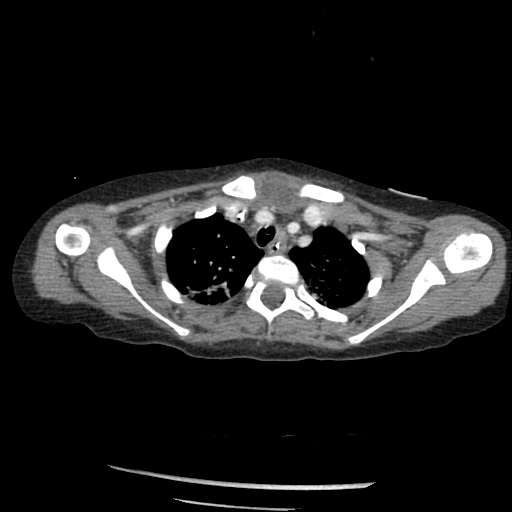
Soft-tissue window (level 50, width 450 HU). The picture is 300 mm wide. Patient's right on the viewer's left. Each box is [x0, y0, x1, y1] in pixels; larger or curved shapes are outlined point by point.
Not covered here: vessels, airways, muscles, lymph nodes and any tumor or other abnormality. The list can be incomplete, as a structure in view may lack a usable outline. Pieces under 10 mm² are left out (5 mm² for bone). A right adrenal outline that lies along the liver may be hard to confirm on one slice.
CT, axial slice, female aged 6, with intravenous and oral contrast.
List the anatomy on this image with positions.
- Right lung: outline 216,213 245,230 257,245 259,259 237,292 202,303 173,284 166,269 165,254 179,225
- Spinal canal: outline 275,284 281,288 283,292 283,299 275,305 267,305 263,302 261,295 268,286
- Esophagus: [266, 238, 285, 254]
- Left lung: outline 322,226 331,226 343,234 363,257 369,270 369,279 362,296 345,307 332,308 320,302 308,289 297,266 290,258 290,251 294,247 309,244 314,232
- Bones: outline 62,224 66,224 72,227 81,227 87,232 90,241 84,252 78,255 70,255 64,253 58,248 55,242 55,235 58,228; outline 110,247 113,250 116,259 126,271 133,288 140,298 161,316 176,325 186,329 188,332 185,335 181,335 169,324 152,313 126,287 100,270 98,266 98,257 104,250; outline 162,226 170,229 171,236 164,248 160,252 158,252 155,248 155,238 158,230; [162, 280, 181, 303]; [195, 205, 215, 217]; outline 241,176 249,177 253,180 255,191 255,195 253,197 238,197 230,195 222,189 227,183; [246, 275, 253, 287]; outline 258,282 265,284 259,299 271,311 278,308 284,302 286,298 285,289 287,287 294,291 294,295 299,300 300,297 298,295 298,287 302,285 307,293 320,305 343,314 346,317 346,320 344,322 336,322 326,319 320,316 310,304 304,301 303,302 313,311 313,314 309,318 306,318 298,311 287,309 274,316 269,321 262,314 252,309 247,304 247,301; outline 272,256 282,256 295,266 297,271 297,281 295,283 286,283 271,278 265,279 259,271 258,265 264,258; outline 307,184 339,192 342,195 343,199 338,202 326,202 320,199 303,196 300,193 302,188; outline 427,260 429,260 438,269 443,276 445,282 442,284 431,285 415,303 369,333 360,341 354,343 351,342 349,338 379,323 405,302 410,294 414,280; [352, 238, 365, 253]; [368, 276, 381, 296]; outline 471,233 483,234 489,239 491,242 490,258 480,267 453,273 446,266 444,260 444,251 458,236 461,234 469,235
- Skin surface: outline 254,158 286,158 384,189 453,202 490,216 510,230 510,300 503,314 494,325 482,331 421,351 342,361 324,358 262,361 243,357 206,359 165,345 125,343 102,337 75,323 43,323 29,317 20,308 12,286 16,253 32,225 57,202 87,188 133,174 176,168 199,169